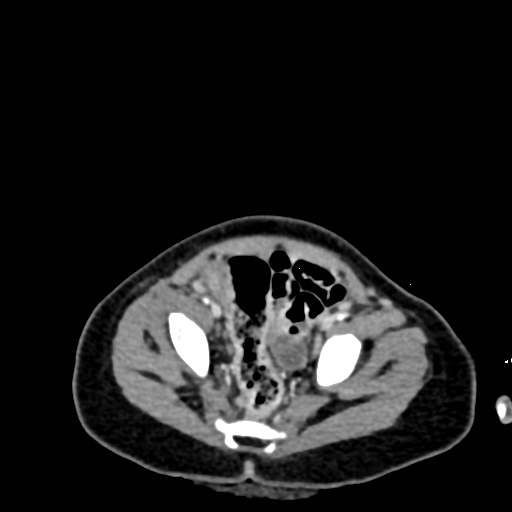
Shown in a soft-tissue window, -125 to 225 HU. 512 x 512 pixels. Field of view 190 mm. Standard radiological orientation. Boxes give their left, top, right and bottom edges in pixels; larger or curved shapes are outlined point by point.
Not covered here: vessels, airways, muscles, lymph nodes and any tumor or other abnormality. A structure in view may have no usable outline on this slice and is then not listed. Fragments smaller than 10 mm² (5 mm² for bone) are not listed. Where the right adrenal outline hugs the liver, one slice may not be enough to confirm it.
Transverse CT slice, girl, younger than 2 years, with contrast.
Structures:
Large intestine: outline (241, 253) (263, 257) (272, 274) (266, 336) (272, 369) (245, 403) (233, 370) (235, 347) (228, 330) (230, 303) (225, 306) (212, 293) (200, 272) (203, 265) (212, 259) (224, 260) (227, 269) (227, 259)
Rectum: outline (274, 368) (281, 376) (284, 384) (284, 392) (281, 400) (276, 408) (267, 415) (259, 419) (249, 417) (245, 412) (248, 400) (254, 391) (271, 375)
Small intestine: outline (275, 244) (281, 244) (288, 251) (333, 270) (343, 271) (350, 297) (320, 317) (311, 328) (309, 337) (280, 344) (272, 358) (267, 341) (273, 271) (265, 255)
Gonad (ovary): outline (296, 341) (305, 342) (306, 344) (306, 364) (301, 370) (298, 371) (282, 369) (276, 363) (275, 355) (281, 346)
Bones: outline (172, 313) (183, 314) (192, 321) (205, 336) (208, 348) (208, 367) (203, 376) (196, 373) (176, 351) (170, 334) (169, 325) (169, 317); outline (219, 419) (227, 424) (239, 421) (257, 422) (267, 426) (278, 433) (283, 433) (284, 436) (274, 438) (261, 438) (253, 435) (233, 434) (231, 438) (236, 444) (236, 447) (230, 447) (225, 442) (225, 434) (216, 427) (215, 423); left=266, top=445, right=273, bottom=451; outline (345, 334) (351, 334) (360, 343) (359, 353) (353, 368) (348, 376) (341, 381) (327, 386) (321, 385) (317, 381) (317, 368) (322, 348) (333, 336)
Skin surface: outline (250, 214) (293, 216) (336, 232) (396, 282) (431, 306) (475, 351) (479, 364) (477, 406) (468, 430) (457, 443) (438, 455) (365, 483) (340, 488) (303, 488) (275, 487) (252, 479) (197, 481) (163, 475) (113, 453) (90, 435) (74, 405) (72, 371) (78, 341) (92, 311) (115, 286) (169, 246) (217, 222)